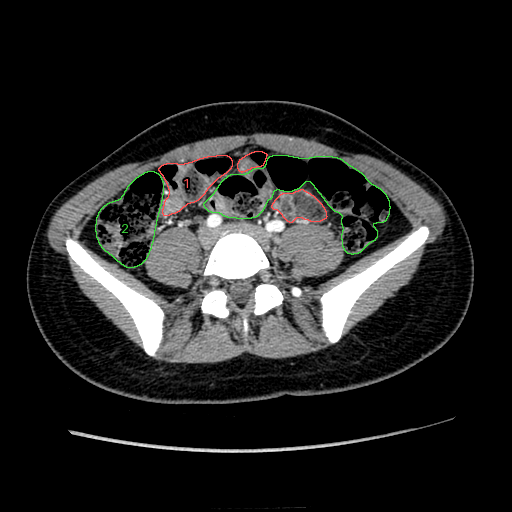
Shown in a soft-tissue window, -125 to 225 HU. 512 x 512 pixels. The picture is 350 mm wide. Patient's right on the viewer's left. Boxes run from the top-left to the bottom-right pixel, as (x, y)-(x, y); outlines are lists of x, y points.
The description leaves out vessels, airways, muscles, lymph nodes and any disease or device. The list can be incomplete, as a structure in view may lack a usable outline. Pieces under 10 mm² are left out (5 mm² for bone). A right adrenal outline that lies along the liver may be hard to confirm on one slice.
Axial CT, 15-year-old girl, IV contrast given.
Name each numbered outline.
1: small intestine
2: large intestine
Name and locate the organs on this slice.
| Structure | Location |
|---|---|
| Large intestine | outline (147, 171) (158, 173) (163, 181) (161, 205) (146, 259) (137, 266) (126, 267) (99, 244) (95, 231) (96, 217) (104, 205) (119, 199) (127, 186); outline (272, 155) (299, 158) (332, 156) (361, 172) (389, 200) (386, 220) (373, 224) (377, 230) (375, 240) (358, 253) (347, 253) (341, 239) (342, 216) (327, 204) (309, 181) (292, 191) (275, 190) (263, 210) (251, 218) (227, 217) (204, 207) (203, 203) (224, 178) (262, 168) |
| Small intestine | outline (216, 155) (229, 156) (232, 160) (231, 168) (219, 177) (198, 200) (188, 203) (175, 213) (163, 215) (162, 209) (169, 190) (158, 168) (166, 163) (183, 164) (199, 158); outline (254, 151) (262, 151) (267, 154) (263, 165) (252, 167) (242, 172) (239, 171) (237, 168) (237, 163) (239, 159); outline (300, 189) (303, 189) (313, 195) (322, 204) (326, 211) (326, 218) (320, 221) (310, 221) (301, 217) (297, 217) (292, 222) (289, 222) (276, 209) (273, 209) (271, 207) (274, 200) (280, 194) (292, 193) |
| Bones | outline (69, 239) (77, 243) (116, 279) (153, 301) (163, 312) (161, 338) (152, 355) (144, 349) (133, 318) (124, 305) (109, 290) (83, 270) (71, 257) (66, 247) (66, 241); outline (215, 290) (222, 291) (226, 296) (225, 307) (228, 311) (228, 314) (223, 318) (213, 314) (205, 313) (201, 307) (201, 303) (205, 296); outline (231, 233) (242, 233) (251, 237) (262, 249) (269, 265) (244, 278) (224, 278) (215, 274) (205, 275) (204, 270) (214, 246) (220, 238); outline (262, 284) (274, 285) (280, 291) (283, 299) (279, 305) (274, 306) (261, 314) (256, 314) (254, 313) (255, 292) (256, 288); (292, 288)-(300, 295); outline (421, 227) (428, 230) (424, 242) (383, 273) (361, 293) (350, 309) (341, 335) (336, 341) (332, 342) (326, 335) (323, 326) (321, 297) (338, 284) (373, 265) |
| Skin surface | outline (238, 100) (285, 100) (326, 110) (363, 130) (434, 180) (459, 215) (471, 246) (473, 287) (461, 323) (442, 346) (412, 367) (377, 383) (340, 393) (285, 396) (228, 405) (185, 406) (139, 401) (87, 382) (54, 354) (40, 333) (30, 308) (26, 270) (32, 242) (44, 212) (69, 183) (148, 127) (189, 108) |